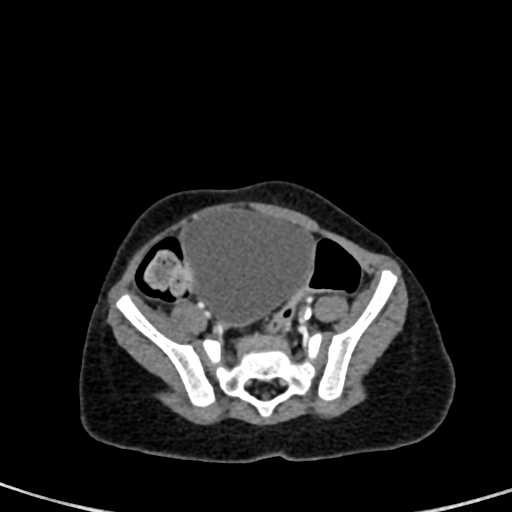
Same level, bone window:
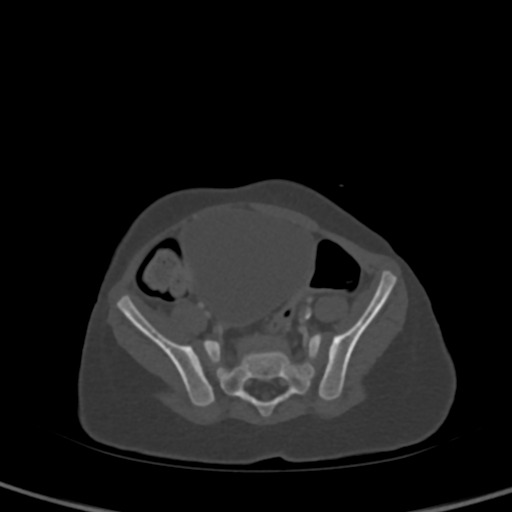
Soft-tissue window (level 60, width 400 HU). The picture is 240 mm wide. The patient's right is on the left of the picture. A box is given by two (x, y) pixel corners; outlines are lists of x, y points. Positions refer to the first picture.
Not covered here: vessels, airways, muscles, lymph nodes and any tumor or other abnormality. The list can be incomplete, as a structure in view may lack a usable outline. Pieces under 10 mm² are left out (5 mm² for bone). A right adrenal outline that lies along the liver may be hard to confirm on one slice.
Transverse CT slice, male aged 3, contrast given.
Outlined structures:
Large intestine: outline (171, 234) (176, 234) (180, 239) (183, 256) (190, 270) (192, 292) (189, 298) (182, 303) (165, 304) (143, 297) (133, 285) (132, 273) (147, 248) (156, 240); outline (324, 236) (342, 244) (360, 261) (363, 273) (357, 294) (350, 296) (337, 292) (308, 293) (298, 302) (293, 317) (277, 331) (269, 332) (266, 327) (272, 317) (307, 286) (314, 260) (316, 241). The urinary bladder is at outline (226, 208) (246, 210) (293, 224) (307, 232) (314, 244) (305, 285) (257, 320) (235, 327) (218, 323) (196, 295) (182, 243) (184, 228) (189, 223) (204, 214). The bones are at outline (125, 295) (129, 297) (145, 319) (164, 337) (180, 345) (191, 346) (199, 359) (203, 374) (212, 388) (214, 397) (212, 402) (204, 406) (196, 405) (192, 402) (179, 372) (168, 355) (139, 330) (117, 306) (117, 302); (203, 340)-(220, 362); outline (271, 351) (283, 353) (289, 362) (295, 366) (309, 363) (313, 367) (314, 373) (309, 386) (303, 393) (291, 394) (278, 402) (271, 412) (264, 416) (249, 401) (227, 393) (221, 387) (216, 371) (221, 367) (230, 372) (241, 364) (246, 355) with a hole (276, 375) (288, 381) (290, 386) (285, 393) (270, 401) (259, 401) (242, 388) (244, 382) (250, 377) (268, 379); (308, 334)-(321, 358); outline (384, 270) (388, 270) (396, 277) (395, 283) (387, 299) (356, 342) (347, 364) (339, 395) (333, 399) (326, 400) (319, 395) (318, 391) (328, 362) (328, 350) (332, 339) (335, 335) (348, 330) (359, 319) (372, 299). Skin surface: outline (273, 180) (299, 184) (327, 198) (382, 238) (412, 271) (427, 296) (454, 371) (453, 398) (442, 422) (428, 436) (406, 447) (303, 462) (267, 460) (234, 465) (184, 461) (119, 449) (95, 439) (84, 427) (79, 412) (82, 351) (107, 270) (132, 224) (150, 205) (175, 192) (229, 188).